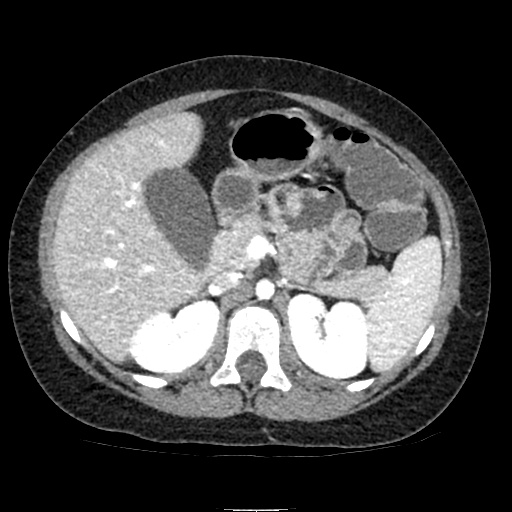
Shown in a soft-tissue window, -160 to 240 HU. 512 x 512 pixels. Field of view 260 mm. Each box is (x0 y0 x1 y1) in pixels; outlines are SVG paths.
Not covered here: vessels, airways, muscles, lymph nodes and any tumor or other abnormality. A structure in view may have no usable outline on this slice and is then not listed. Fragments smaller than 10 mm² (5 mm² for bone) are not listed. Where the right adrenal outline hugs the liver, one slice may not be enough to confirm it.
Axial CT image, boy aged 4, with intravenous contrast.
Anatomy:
Spinal canal: outline M247 351L257 352L262 356L265 362V369L263 373L257 377H245L241 375L236 368L235 363L237 358L242 353Z
Liver: outline M184 112L194 113L201 120L202 135L197 149L186 162L150 167L141 177L138 196L145 214L163 241L188 267L202 274V285L180 305L156 311L142 320L129 338L127 358L122 362L115 361L87 336L60 291L53 259L58 212L74 174L97 150L138 126Z; about 56.4 cm² on this slice
Gallbladder: outline M162 165H175L189 172L207 198L213 219L214 237L211 257L207 266L202 269L190 266L178 255L155 227L143 206L140 195L142 179L149 170Z; about 13.6 cm² on this slice
Spleen: outline M427 236L437 237L441 252V278L435 307L427 325L408 351L387 369L375 371L369 361L367 313L390 289L392 270L400 253Z; about 16.3 cm² on this slice
Stomach: outline M270 110L292 112L308 118L321 136L319 154L307 167L293 175L260 182L255 202L246 210L232 212L217 208L211 196L214 181L222 171L236 165L229 149L233 132L250 116Z; about 17.6 cm² on this slice
Pancreas: outline M248 214L257 221L263 231L262 234L254 235L248 242L247 253L252 261L238 267H227L225 265V260L232 225L235 220L241 216Z; outline M373 266L383 267L387 271L389 274V286L382 296L367 306L357 298L329 295L318 291L316 287L319 284L336 281L359 270Z; about 7.6 cm² on this slice
Duodenum: outline M221 230L228 231V238L223 264L215 275L206 278L204 276L212 261L214 243L218 233Z; (217 211 234 224); about 2.0 cm² on this slice
Small intestine: outline M286 182L307 188L328 184L341 192L345 205L360 215V233L367 246V260L362 267L340 277H327L311 283L293 281L284 275L277 258L275 236L260 223L252 209L262 193Z; about 21.6 cm² on this slice
Large intestine: outline M339 125L371 135L418 176L425 191L421 207L427 228L405 246L387 251L375 246L367 237L364 222L368 211L347 192L344 170L337 168L323 153L325 136Z; about 19.5 cm² on this slice
Right adrenal gland: (194 291 208 298)
Left adrenal gland: (286 284 315 291)
Right kidney: outline M201 300L215 303L219 314L213 339L198 361L177 371L158 372L144 368L134 359L130 342L137 328L146 319L163 311L173 318L182 308Z; about 11.8 cm² on this slice
Left kidney: outline M298 294L319 298L328 311L340 301L351 302L362 310L366 361L360 371L348 377H329L315 371L300 358L292 342L288 324V305Z; about 13.6 cm² on this slice
Skeleton: (61 311 80 341); (134 375 166 388); outline M248 306L267 310L278 324L279 366L291 385L285 391L279 387L261 384V379L268 367L264 355L257 349L256 344L236 358L234 367L240 377L237 383L213 385L210 381L224 362L231 319L236 312Z; (347 379 373 391); (415 325 434 353)
Outer skin contour: outline M223 55L300 60L341 72L386 92L411 109L434 132L475 198L485 227L490 261L489 305L479 349L465 381L445 409L426 427L402 441L361 450L225 447L147 441L98 429L69 415L43 390L24 357L10 307L8 247L16 209L35 171L64 134L93 106L118 88L168 66Z